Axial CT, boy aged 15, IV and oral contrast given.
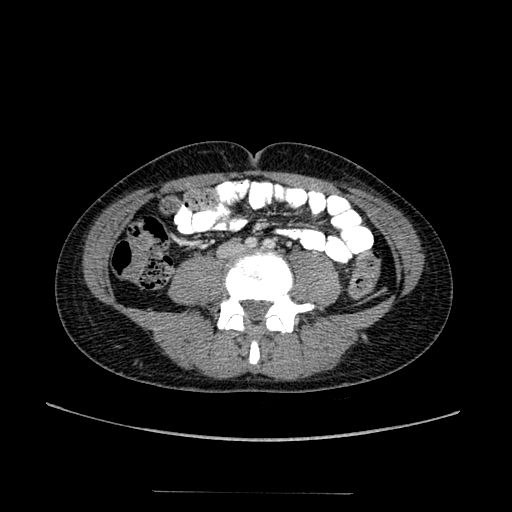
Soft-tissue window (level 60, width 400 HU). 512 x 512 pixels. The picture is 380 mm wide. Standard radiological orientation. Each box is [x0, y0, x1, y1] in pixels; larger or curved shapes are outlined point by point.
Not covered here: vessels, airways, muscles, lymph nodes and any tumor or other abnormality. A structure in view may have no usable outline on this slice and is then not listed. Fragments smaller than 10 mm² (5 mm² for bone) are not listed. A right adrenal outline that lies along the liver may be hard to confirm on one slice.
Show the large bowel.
Outline 143,215 155,216 165,224 169,234 168,248 174,259 174,267 169,280 163,288 157,290 146,290 129,281 118,280 112,274 109,265 115,242 125,236 126,228 133,220; [157, 186, 219, 214]; [348, 249, 383, 300]; area 34.4 cm².
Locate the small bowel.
Outline 236,179 269,180 288,188 341,196 361,216 363,225 372,231 374,240 347,263 338,263 322,251 305,248 296,239 271,231 281,227 300,227 338,236 341,230 330,225 329,212 324,209 311,214 307,203 293,208 286,202 275,200 255,211 244,199 236,202 231,212 249,220 236,232 186,234 176,229 173,216 183,207 193,213 218,212 222,204 217,185; area 37.8 cm².
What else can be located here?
Bone: outline 257,252 261,254 270,252 280,257 287,265 292,278 287,295 292,302 313,305 311,309 300,311 294,316 290,332 270,330 266,326 265,315 274,303 261,299 238,301 244,312 242,330 220,329 217,325 220,305 230,297 225,284 228,272 241,258 255,255; [249, 341, 259, 364]
Body surface (skin): outline 216,140 232,142 252,151 282,142 322,148 362,167 414,207 438,236 451,272 449,313 429,347 408,364 381,377 346,387 302,393 200,393 153,387 104,369 85,355 66,332 56,305 56,268 73,226 100,196 134,170 176,148